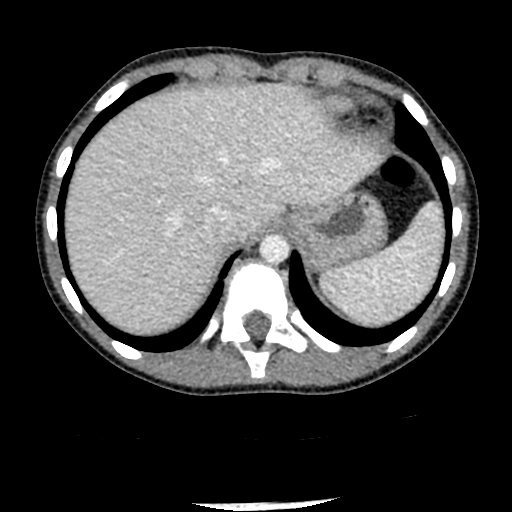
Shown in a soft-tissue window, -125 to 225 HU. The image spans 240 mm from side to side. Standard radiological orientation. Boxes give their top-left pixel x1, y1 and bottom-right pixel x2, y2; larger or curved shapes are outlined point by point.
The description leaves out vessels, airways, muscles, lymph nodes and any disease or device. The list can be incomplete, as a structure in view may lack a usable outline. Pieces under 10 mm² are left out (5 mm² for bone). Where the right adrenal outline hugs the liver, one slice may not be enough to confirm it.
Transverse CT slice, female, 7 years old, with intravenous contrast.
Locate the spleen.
Outline [428, 201, 434, 201, 441, 214, 443, 245, 437, 272, 425, 295, 409, 311, 379, 326, 364, 325, 340, 311, 320, 287, 320, 274, 385, 249]; 18.1 cm².
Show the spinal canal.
Outline [252, 311, 265, 312, 270, 317, 269, 329, 267, 333, 261, 338, 250, 337, 244, 329, 242, 318, 245, 314].
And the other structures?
- Right lung: outline [69, 171, 70, 171, 70, 175, 68, 177, 68, 180, 67, 181, 67, 186, 65, 190, 65, 196, 63, 198, 63, 207, 62, 208, 63, 211, 61, 218, 61, 221, 62, 222, 61, 224, 62, 226, 62, 246, 64, 248, 64, 255, 62, 253, 62, 244, 59, 237, 59, 201, 61, 196, 61, 190, 63, 186, 63, 183]; outline [164, 75, 167, 75, 168, 78, 160, 87, 134, 99, 130, 103, 122, 107, 116, 113, 114, 113, 95, 131, 87, 140, 78, 155, 74, 158, 74, 153, 80, 139, 95, 118, 102, 111, 113, 104, 131, 88, 149, 78]; outline [218, 283, 220, 284, 219, 298, 207, 322, 188, 343, 176, 349, 148, 351, 146, 349, 133, 347, 114, 338, 106, 332, 89, 310, 92, 310, 108, 326, 118, 332, 134, 338, 158, 338, 179, 330, 192, 320, 204, 307]; 7.4 cm²
- Left lung: outline [293, 254, 299, 257, 307, 287, 315, 299, 336, 318, 356, 328, 383, 330, 397, 324, 415, 312, 426, 301, 425, 306, 420, 315, 406, 329, 386, 341, 368, 345, 347, 345, 333, 341, 308, 322, 294, 299, 290, 290, 290, 263]; outline [398, 105, 401, 105, 423, 129, 439, 159, 450, 204, 449, 224, 447, 224, 446, 210, 444, 208, 442, 196, 432, 174, 418, 159, 403, 149, 396, 141, 396, 107]; 10.6 cm²
- Heart: outline [336, 84, 350, 84, 365, 88, 379, 94, 389, 104, 393, 114, 394, 129, 391, 143, 386, 149, 378, 150, 362, 145, 342, 133, 330, 122, 322, 106, 321, 92, 326, 86]; 7.8 cm²
- Liver: outline [202, 79, 263, 81, 315, 88, 323, 115, 337, 132, 360, 146, 386, 155, 365, 177, 333, 200, 309, 208, 288, 208, 265, 232, 226, 248, 201, 305, 182, 325, 160, 335, 133, 335, 107, 322, 88, 302, 74, 277, 64, 232, 64, 209, 70, 179, 82, 150, 111, 118, 148, 94]; 108.9 cm²
- Stomach: outline [355, 190, 370, 192, 381, 203, 388, 223, 385, 245, 342, 265, 318, 272, 310, 271, 302, 244, 285, 224, 284, 216, 289, 211, 325, 206]; 12.5 cm²
- Large intestine: outline [392, 154, 399, 154, 403, 156, 414, 166, 417, 172, 417, 178, 412, 187, 407, 189, 394, 189, 389, 187, 380, 180, 378, 176, 378, 168, 382, 161]; 2.4 cm²
- Bones: x1=46 y1=207 x2=57 y2=239; x1=56 y1=147 x2=71 y2=176; x1=61 y1=278 x2=82 y2=312; x1=95 y1=82 x2=126 y2=110; x1=112 y1=341 x2=140 y2=359; x1=203 y1=319 x2=217 y2=339; outline [250, 264, 269, 267, 280, 277, 287, 302, 285, 319, 306, 341, 302, 351, 296, 351, 278, 342, 268, 342, 266, 336, 271, 326, 271, 316, 257, 308, 241, 317, 248, 340, 239, 342, 238, 346, 232, 340, 222, 340, 224, 310, 231, 281, 242, 267]; outline [241, 349, 243, 351, 251, 351, 256, 353, 268, 353, 267, 360, 263, 369, 264, 374, 262, 377, 252, 376, 250, 366]; outline [296, 310, 299, 312, 302, 319, 313, 330, 329, 341, 336, 344, 339, 347, 338, 350, 330, 352, 322, 349, 306, 332, 297, 324, 294, 323, 291, 320, 291, 316]; x1=387 y1=327 x2=416 y2=351; x1=404 y1=94 x2=427 y2=124; x1=439 y1=263 x2=455 y2=295; x1=442 y1=157 x2=456 y2=184; x1=452 y1=207 x2=462 y2=235
- Skin surface: outline [193, 46, 222, 46, 261, 52, 320, 51, 371, 62, 403, 79, 455, 141, 469, 166, 477, 193, 479, 227, 475, 265, 467, 292, 454, 317, 439, 337, 414, 359, 380, 379, 338, 393, 195, 395, 161, 387, 121, 369, 92, 347, 62, 315, 46, 287, 36, 241, 38, 195, 48, 158, 79, 112, 122, 68, 148, 54]